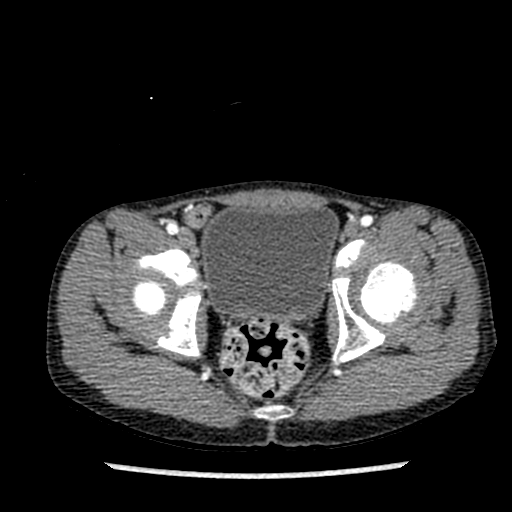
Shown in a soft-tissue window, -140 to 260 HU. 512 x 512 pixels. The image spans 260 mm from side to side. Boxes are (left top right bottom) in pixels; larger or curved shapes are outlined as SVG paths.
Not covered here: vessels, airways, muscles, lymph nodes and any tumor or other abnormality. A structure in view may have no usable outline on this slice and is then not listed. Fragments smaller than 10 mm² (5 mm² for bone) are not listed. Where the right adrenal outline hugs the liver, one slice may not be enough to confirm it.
Axial CT image, 8 y, boy, IV and oral contrast given.
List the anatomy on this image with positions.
| Structure | Location |
|---|---|
| Head of the right femur | (135 282 163 311) |
| Small bowel | (185 203 212 226) |
| Bladder | outline M309 205L330 208L339 220L320 312L299 319L281 315L227 318L216 313L208 294L201 254L202 235L211 219L231 206L279 209Z |
| Rectum | outline M274 318L291 320L303 329L309 341V361L301 380L291 390L271 399L258 400L250 396L222 366L220 341L224 329L233 322Z |
| Head of the left femur | outline M383 263L395 264L407 270L412 276L416 287L415 297L408 310L398 319L391 321L378 320L371 316L361 300L362 288L367 277L378 265Z |
| Remaining bones | outline M167 250H180L184 252L188 257V265L195 271L194 277L183 284H178L168 277L160 269L151 266L144 267L141 265L140 262L143 257L156 255Z; (158 296 200 355); (257 406 290 417); outline M337 278H347L349 281L347 298L352 311L379 331L384 337L380 344L345 361L336 360L334 357L339 337L340 323L332 283Z; (336 240 362 266) |
| Body surface (skin) | outline M254 180L308 182L358 194L413 201L439 208L461 221L475 238L483 256L495 327L491 354L472 389L443 413L392 435L345 447L304 449L218 447L163 439L106 419L66 397L56 387L48 370L46 321L54 269L73 232L93 215L118 204Z |